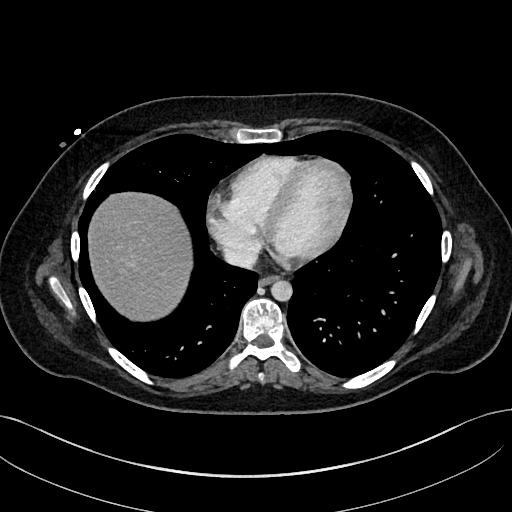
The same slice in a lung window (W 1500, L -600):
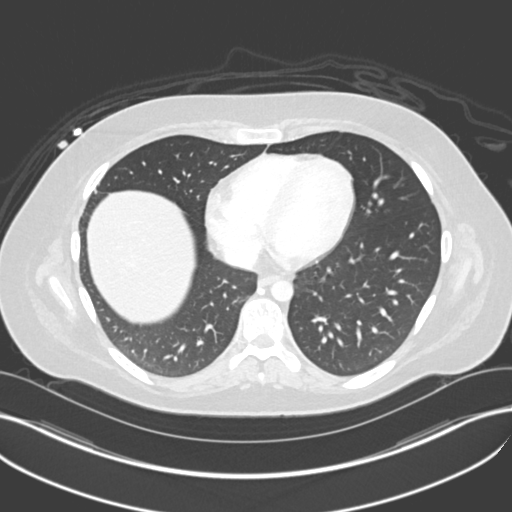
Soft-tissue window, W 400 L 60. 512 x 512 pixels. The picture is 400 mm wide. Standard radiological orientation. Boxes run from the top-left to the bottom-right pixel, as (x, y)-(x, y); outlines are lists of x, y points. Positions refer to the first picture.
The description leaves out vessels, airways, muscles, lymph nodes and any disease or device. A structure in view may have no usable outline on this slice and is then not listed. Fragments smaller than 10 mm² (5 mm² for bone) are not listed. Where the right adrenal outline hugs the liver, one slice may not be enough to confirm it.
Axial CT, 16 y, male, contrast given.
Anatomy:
Spinal canal: (256, 335)-(269, 346)
Right lung: outline (176, 134) (189, 134) (224, 144) (263, 144) (265, 149) (221, 178) (209, 191) (205, 204) (207, 248) (222, 262) (254, 272) (257, 275) (255, 291) (242, 306) (237, 328) (221, 353) (194, 373) (166, 377) (151, 373) (129, 359) (102, 328) (90, 294) (80, 278) (78, 223) (90, 195) (113, 164) (149, 142) with a hole (127, 189) (155, 193) (175, 203) (182, 210) (194, 239) (196, 265) (182, 303) (167, 318) (149, 324) (129, 322) (103, 299) (93, 283) (87, 259) (87, 223) (93, 210) (109, 193)
Left lung: outline (330, 130) (368, 136) (400, 156) (429, 195) (441, 223) (439, 273) (411, 330) (386, 359) (356, 375) (335, 375) (313, 363) (296, 344) (287, 317) (296, 273) (316, 264) (333, 248) (348, 223) (354, 204) (352, 176) (337, 161) (318, 153) (282, 155) (267, 153) (262, 148) (265, 144) (288, 142) with a hole (318, 316) (324, 317) (326, 321) (313, 322) (312, 320)
Heart: outline (264, 153) (320, 156) (338, 164) (350, 177) (352, 203) (338, 239) (327, 250) (293, 271) (266, 271) (232, 265) (209, 247) (206, 214) (212, 190) (220, 181)
Esophagus: (260, 276)-(282, 285)
Liver: outline (119, 192) (140, 192) (169, 202) (178, 210) (189, 233) (193, 265) (187, 287) (178, 304) (159, 319) (137, 322) (126, 318) (105, 298) (92, 274) (88, 226) (98, 207) (111, 194)
Skeleton: outline (51, 278) (54, 278) (63, 288) (71, 305) (70, 307) (52, 289) (52, 285) (50, 282); (71, 232)-(79, 260); outline (80, 288) (83, 288) (89, 297) (95, 315) (94, 321) (89, 316) (82, 303) (79, 294); outline (104, 164) (107, 164) (105, 171) (94, 188) (86, 197) (84, 197) (84, 190) (89, 179) (94, 172); outline (110, 348) (119, 352) (143, 371) (151, 382) (147, 383) (142, 381) (122, 367) (110, 354); outline (259, 299) (269, 300) (279, 308) (282, 318) (281, 324) (283, 326) (280, 343) (283, 348) (293, 354) (299, 362) (299, 369) (297, 371) (292, 371) (276, 355) (271, 355) (263, 360) (251, 353) (234, 367) (230, 367) (232, 358) (240, 354) (249, 344) (258, 348) (268, 348) (275, 343) (266, 331) (259, 333) (249, 341) (244, 336) (243, 311) (252, 300); (237, 129)-(281, 142); outline (390, 361) (394, 362) (393, 366) (382, 376) (367, 385) (355, 388) (349, 388) (344, 386) (344, 384) (353, 378) (373, 370); outline (413, 162) (417, 164) (428, 177) (431, 184) (431, 193) (425, 187) (414, 170) (412, 166); outline (432, 296) (435, 297) (434, 303) (423, 323) (415, 332) (416, 321) (424, 305); (442, 232)-(451, 261)
Outer skin contour: outline (301, 92) (365, 96) (395, 104) (424, 118) (449, 139) (510, 220) (510, 323) (484, 359) (455, 373) (423, 375) (376, 399) (344, 409) (289, 415) (217, 415) (166, 411) (129, 401) (85, 381) (49, 373) (20, 348) (1, 318) (1, 241) (42, 177) (68, 147) (112, 115) (152, 100) (175, 96) (259, 96)